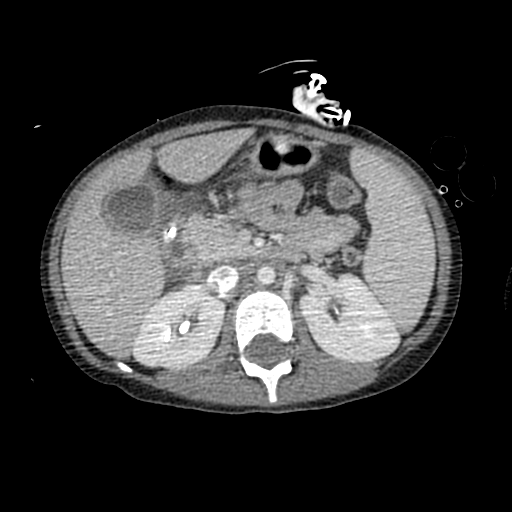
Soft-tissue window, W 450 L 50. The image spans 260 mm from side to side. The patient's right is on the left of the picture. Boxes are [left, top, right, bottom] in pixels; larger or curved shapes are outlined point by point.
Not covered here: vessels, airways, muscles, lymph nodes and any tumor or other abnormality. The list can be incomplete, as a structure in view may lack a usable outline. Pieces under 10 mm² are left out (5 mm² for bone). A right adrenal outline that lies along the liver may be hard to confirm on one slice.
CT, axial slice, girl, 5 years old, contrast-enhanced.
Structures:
[{"structure": "vertebral canal", "location": ["[249, 336, 284, 364]"]},
{"structure": "liver", "location": ["outline 146,148 151,149 151,156 140,177 109,189 99,208 103,223 114,234 152,239 159,248 162,262 162,289 138,318 127,356 121,359 100,349 79,325 64,288 62,246 72,210 90,181 118,160", "outline 247,127 252,127 253,130 218,169 201,180 195,182 182,181 164,171 157,162 158,150 165,144 185,138"]},
{"structure": "gallbladder", "location": ["outline 140,181 152,184 157,192 159,216 156,226 150,232 142,235 129,235 113,230 108,226 102,214 102,207 106,196 113,190"]},
{"structure": "spleen", "location": ["outline 355,147 385,158 409,177 431,229 434,267 430,290 421,315 405,333 362,271 372,229 366,197 350,164 350,153"]},
{"structure": "stomach", "location": ["[237, 134, 319, 180]"]},
{"structure": "pancreas", "location": ["[186, 215, 239, 257]"]},
{"structure": "duodenum", "location": ["[159, 216, 182, 243]"]},
{"structure": "small bowel", "location": ["outline 288,180 295,180 302,186 302,194 295,209 296,216 302,217 314,211 350,216 358,225 354,236 328,252 302,253 291,258 271,259 267,254 269,248 282,243 288,235 284,231 262,229 245,218 240,213 240,198"]},
{"structure": "large bowel", "location": ["[325, 173, 361, 209]", "[343, 247, 360, 266]"]},
{"structure": "right kidney", "location": ["outline 193,284 199,285 225,304 221,328 210,352 199,363 182,368 164,369 143,365 133,356 132,346 147,311 166,294"]},
{"structure": "left kidney", "location": ["outline 345,273 354,274 361,280 399,334 397,347 377,360 354,362 329,354 316,343 304,319 300,307 303,292 315,284 329,285"]},
{"structure": "bone", "location": ["[118, 363, 130, 371]", "[235, 291, 292, 348]", "outline 242,358 244,358 250,363 254,363 267,370 272,369 279,363 286,361 289,362 291,369 287,373 283,373 277,379 275,385 275,401 270,401 268,389 260,377 248,375 246,373 242,365"]},
{"structure": "body surface (skin)", "location": ["outline 218,104 267,106 297,112 343,129 353,125 366,128 410,156 439,187 451,207 459,233 461,288 445,336 414,375 380,393 333,407 288,413 212,413 138,399 91,377 70,358 48,316 40,281 44,235 60,197 85,166 131,134 179,112"]}]